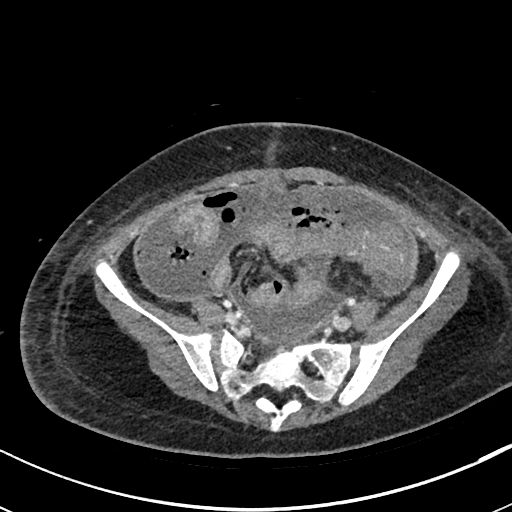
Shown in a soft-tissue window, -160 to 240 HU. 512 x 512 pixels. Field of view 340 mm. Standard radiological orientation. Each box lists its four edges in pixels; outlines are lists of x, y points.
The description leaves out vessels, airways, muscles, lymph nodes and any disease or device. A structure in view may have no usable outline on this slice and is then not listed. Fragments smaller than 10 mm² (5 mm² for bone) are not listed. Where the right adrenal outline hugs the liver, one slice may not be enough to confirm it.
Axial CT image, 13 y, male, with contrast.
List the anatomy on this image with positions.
- Small bowel: left=174, top=205, right=219, bottom=246; left=214, top=259, right=231, bottom=290; left=248, top=267, right=325, bottom=309; outline (265, 223) (277, 224) (284, 231) (295, 253) (292, 260) (287, 263) (281, 263) (277, 261) (270, 254) (268, 245) (254, 235) (255, 230) (260, 225); area 21.0 cm²
- Bone: outline (102, 262) (109, 266) (136, 304) (172, 330) (187, 336) (196, 336) (204, 333) (211, 336) (208, 354) (217, 384) (215, 390) (205, 386) (193, 372) (177, 341) (170, 333) (146, 315) (123, 302) (110, 291) (96, 272) (96, 268); outline (224, 331) (243, 348) (235, 364) (238, 370) (250, 372) (279, 354) (291, 352) (298, 346) (316, 343) (348, 344) (351, 348) (349, 367) (335, 387) (334, 394) (325, 401) (309, 397) (294, 383) (277, 386) (264, 381) (252, 386) (239, 399) (234, 400) (226, 394) (222, 383) (222, 374) (228, 367) (222, 362) (220, 349) with a hole (304, 355) (318, 363) (322, 379) (307, 376) (296, 369) (297, 363); outline (260, 398) (264, 398) (269, 401) (277, 410) (280, 410) (286, 404) (294, 400) (297, 401) (300, 404) (300, 406) (297, 410) (289, 413) (281, 421) (277, 429) (274, 430) (272, 428) (272, 420) (277, 416) (277, 414) (274, 411) (266, 412) (261, 409) (256, 404) (256, 402); outline (451, 252) (457, 256) (458, 264) (442, 290) (394, 339) (375, 375) (363, 392) (353, 401) (344, 404) (340, 401) (340, 395) (354, 375) (360, 362) (359, 354) (361, 347) (375, 344) (385, 339) (416, 312) (423, 303) (444, 258)
- Body surface (skin): outline (244, 122) (313, 124) (371, 140) (452, 184) (510, 229) (510, 389) (440, 423) (390, 441) (345, 453) (293, 459) (219, 459) (138, 447) (70, 423) (42, 403) (24, 371) (19, 332) (26, 294) (51, 246) (102, 193) (154, 154) (203, 130)